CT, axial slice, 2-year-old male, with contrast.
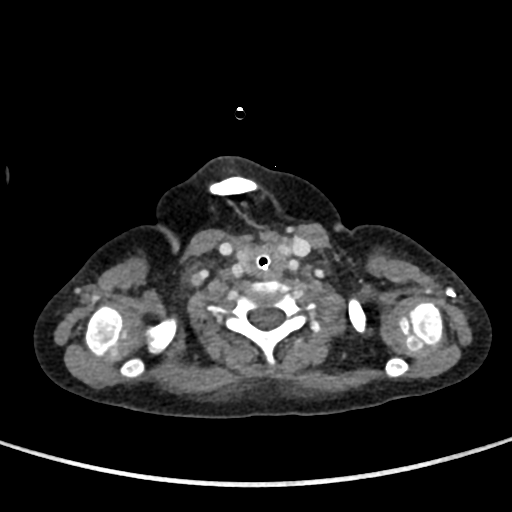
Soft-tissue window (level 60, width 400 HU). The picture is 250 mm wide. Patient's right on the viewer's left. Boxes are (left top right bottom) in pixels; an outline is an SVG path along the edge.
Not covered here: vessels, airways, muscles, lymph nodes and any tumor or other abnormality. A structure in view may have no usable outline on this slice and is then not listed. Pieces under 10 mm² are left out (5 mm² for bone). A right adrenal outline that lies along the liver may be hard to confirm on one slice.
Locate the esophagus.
At (261 268 281 279).
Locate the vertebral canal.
At (250 307 283 329).
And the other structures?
- Bone: (86 307 121 354); (121 360 143 376); (148 320 175 351); (210 177 256 194); outline M241 298L247 299L254 305L253 308L246 312V319L251 325L261 331H270L275 329L286 320L296 316H302L304 318V322L300 327L289 332L273 346L271 351L273 359L272 363L268 360L263 349L256 342L242 333L229 328L226 324L227 320L230 318L237 317L233 310L236 307L238 300Z; (254 281 287 291); (275 295 298 316); (349 300 365 331); (386 358 407 375); (400 319 408 333); (410 303 441 343)
- Body surface (skin): outline M222 156H238L302 178L328 197L348 228L357 224L391 228L414 240L448 266L475 295L489 320L491 339L481 364L462 381L426 395L317 417H167L91 401L55 383L42 368L34 348L36 322L48 301L97 249L135 226L151 224L156 218L157 205L167 191L207 162Z